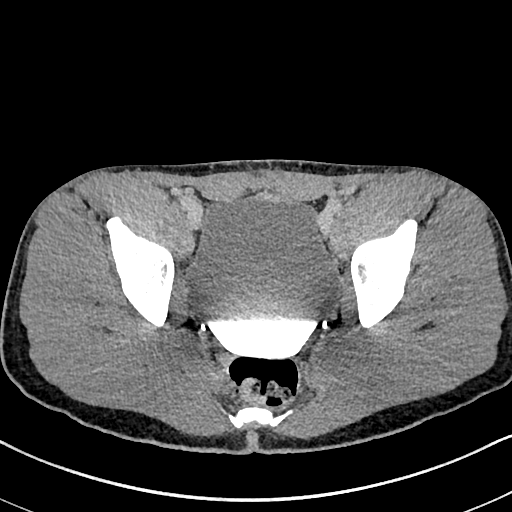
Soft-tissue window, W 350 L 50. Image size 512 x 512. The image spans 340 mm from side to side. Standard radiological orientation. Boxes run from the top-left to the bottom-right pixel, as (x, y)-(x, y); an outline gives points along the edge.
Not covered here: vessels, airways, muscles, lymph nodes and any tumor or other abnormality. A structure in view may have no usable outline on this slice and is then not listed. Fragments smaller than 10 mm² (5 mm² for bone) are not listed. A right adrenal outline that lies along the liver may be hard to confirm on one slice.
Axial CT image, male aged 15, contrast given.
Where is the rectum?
Outline (232, 355) (294, 360) (300, 372) (300, 382) (289, 406) (282, 412) (275, 413) (260, 405) (244, 407) (227, 405) (220, 391) (218, 373) (221, 365).
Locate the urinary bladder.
Outline (242, 198) (291, 201) (311, 206) (317, 216) (323, 245) (340, 278) (341, 292) (337, 305) (321, 318) (299, 350) (289, 357) (255, 357) (230, 351) (196, 312) (188, 295) (187, 273) (198, 248) (206, 207) (213, 202).
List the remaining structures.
Bones: outline (112, 217) (118, 217) (137, 236) (162, 246) (172, 257) (174, 265) (172, 288) (167, 313) (160, 326) (146, 319) (123, 292) (106, 226); outline (248, 407) (258, 407) (266, 409) (271, 413) (273, 418) (283, 415) (290, 410) (291, 412) (274, 426) (268, 423) (260, 423) (254, 419) (248, 422) (244, 422) (240, 427) (236, 427) (231, 422) (229, 417) (231, 415) (235, 417) (241, 409); outline (409, 219) (415, 221) (417, 228) (403, 295) (378, 322) (364, 327) (359, 319) (351, 276) (353, 253) (358, 246) (367, 241) (391, 235)
Skin surface: outline (267, 159) (413, 166) (441, 174) (479, 197) (495, 216) (510, 248) (511, 382) (455, 411) (373, 441) (311, 453) (225, 455) (166, 449) (97, 431) (30, 399) (1, 369) (1, 300) (22, 231) (33, 211) (50, 193) (81, 174) (110, 166)